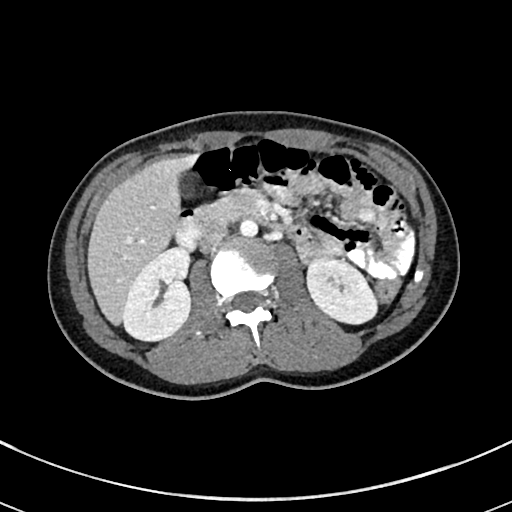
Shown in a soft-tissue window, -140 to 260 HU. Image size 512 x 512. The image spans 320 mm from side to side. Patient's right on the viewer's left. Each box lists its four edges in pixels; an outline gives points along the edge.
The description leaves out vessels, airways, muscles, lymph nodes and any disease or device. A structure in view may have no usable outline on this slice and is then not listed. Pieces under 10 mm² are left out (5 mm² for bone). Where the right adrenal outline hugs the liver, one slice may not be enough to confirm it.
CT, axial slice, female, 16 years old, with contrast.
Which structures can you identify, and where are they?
[{"structure": "liver", "location": ["outline (193, 154) (198, 154) (193, 165) (176, 175) (180, 203) (173, 234) (166, 248) (133, 279) (127, 290) (121, 323) (114, 325) (96, 300) (88, 272) (88, 250) (96, 216) (107, 196) (130, 176) (156, 162)"]},
{"structure": "right kidney", "location": ["outline (174, 247) (183, 248) (189, 255) (187, 273) (182, 281) (190, 297) (189, 315) (182, 326) (169, 337) (156, 341) (138, 339) (129, 334) (123, 325) (129, 290) (139, 273) (151, 261)"]},
{"structure": "duodenum", "location": ["left=175, top=208, right=215, bottom=251", "outline (257, 212) (260, 213) (268, 222) (271, 223) (284, 225) (298, 224) (304, 227) (307, 232) (306, 238) (303, 241) (296, 242) (291, 240) (285, 232) (258, 223) (252, 218) (252, 214)"]},
{"structure": "gallbladder", "location": ["left=177, top=171, right=204, bottom=200"]},
{"structure": "large intestine", "location": ["outline (264, 138) (285, 146) (307, 150) (309, 153) (307, 163) (296, 170) (284, 168) (268, 173) (251, 185) (239, 185) (225, 191) (208, 187) (201, 175) (192, 169) (201, 152) (223, 146) (244, 146)", "left=374, top=277, right=402, bottom=304"]},
{"structure": "pancreas", "location": ["outline (236, 195) (249, 196) (253, 200) (256, 210) (249, 215) (232, 221) (225, 227) (219, 228) (217, 222) (213, 218) (198, 209) (202, 206) (210, 205) (222, 198)"]},
{"structure": "spinal canal", "location": ["left=230, top=290, right=261, bottom=312"]},
{"structure": "small intestine", "location": ["outline (328, 154) (356, 158) (401, 196) (415, 240) (413, 260) (405, 275) (375, 277) (346, 256) (319, 257) (307, 265) (300, 260) (296, 245) (307, 238) (308, 231) (294, 221) (309, 212) (318, 212) (345, 229) (368, 230) (373, 226) (369, 221) (344, 219) (339, 213) (341, 198) (334, 191) (308, 193) (300, 205) (289, 207) (260, 188) (265, 176) (286, 169) (297, 171) (306, 166) (310, 158)"]},
{"structure": "left kidney", "location": ["outline (321, 258) (341, 259) (353, 266) (363, 276) (377, 303) (377, 312) (372, 318) (359, 324) (345, 323) (329, 316) (314, 302) (308, 291) (307, 269) (310, 262)"]},
{"structure": "bones", "location": ["left=211, top=250, right=273, bottom=298", "outline (259, 306) (264, 310) (267, 310) (270, 313) (271, 317) (268, 320) (260, 321) (257, 325) (259, 338) (258, 345) (253, 337) (251, 328) (249, 326) (243, 323) (239, 323) (233, 326) (226, 317) (226, 315) (228, 312) (234, 310) (249, 313)", "left=414, top=271, right=422, bottom=281"]},
{"structure": "skin surface", "location": ["outline (239, 110) (282, 110) (329, 118) (379, 132) (407, 150) (437, 185) (453, 220) (459, 248) (459, 275) (453, 298) (438, 323) (411, 351) (375, 373) (337, 387) (301, 389) (276, 383) (257, 383) (220, 397) (186, 400) (154, 395) (124, 385) (99, 371) (73, 347) (52, 311) (47, 267) (50, 242) (58, 218) (87, 172) (120, 144) (185, 120)"]}]